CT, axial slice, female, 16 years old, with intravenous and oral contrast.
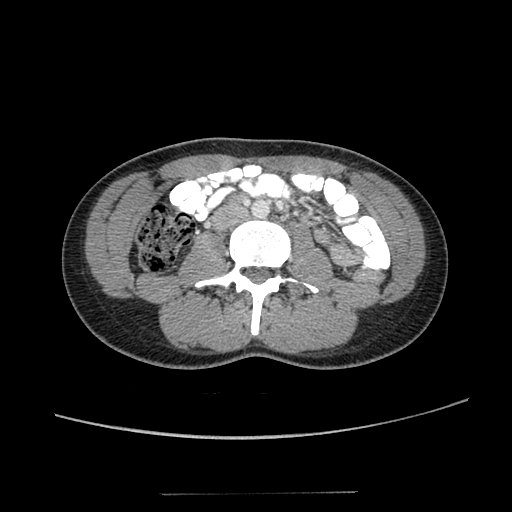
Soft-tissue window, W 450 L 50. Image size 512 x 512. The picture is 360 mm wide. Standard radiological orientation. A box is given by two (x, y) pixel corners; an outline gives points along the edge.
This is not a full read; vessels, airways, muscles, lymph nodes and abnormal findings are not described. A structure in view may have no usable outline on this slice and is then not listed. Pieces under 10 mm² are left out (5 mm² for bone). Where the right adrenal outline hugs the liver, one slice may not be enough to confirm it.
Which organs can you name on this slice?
Large intestine and small intestine.
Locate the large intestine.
Outline (162, 198) (165, 198) (173, 209) (190, 214) (196, 222) (196, 231) (186, 251) (169, 271) (162, 274) (150, 274) (143, 270) (139, 264) (139, 244) (135, 233) (150, 208); (354, 269)-(385, 285); 18.2 cm².
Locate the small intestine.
Outline (245, 163) (260, 164) (266, 171) (279, 176) (308, 173) (330, 176) (343, 183) (347, 193) (357, 200) (360, 214) (376, 221) (389, 253) (388, 267) (340, 265) (331, 257) (328, 248) (316, 240) (313, 229) (318, 225) (325, 227) (335, 242) (348, 240) (323, 192) (295, 190) (291, 195) (297, 204) (294, 207) (285, 198) (252, 196) (237, 191) (201, 222) (192, 212) (168, 200) (173, 184) (179, 179); 40.2 cm².
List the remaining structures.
Bones: outline (254, 220) (277, 224) (286, 232) (290, 241) (290, 256) (280, 266) (251, 265) (242, 266) (239, 269) (243, 276) (255, 284) (263, 283) (276, 276) (283, 280) (277, 291) (267, 294) (262, 302) (259, 329) (256, 335) (251, 332) (250, 327) (253, 304) (249, 291) (244, 289) (239, 292) (233, 281) (227, 285) (217, 283) (196, 286) (199, 281) (220, 277) (233, 270) (236, 263) (229, 253) (232, 232) (244, 222); (306, 284)-(318, 292)
Skin surface: outline (201, 138) (306, 140) (330, 144) (367, 156) (410, 183) (435, 213) (447, 248) (443, 295) (422, 333) (386, 357) (341, 369) (312, 369) (267, 357) (246, 357) (200, 369) (176, 369) (134, 359) (94, 335) (74, 309) (62, 273) (64, 235) (75, 208) (96, 182) (120, 164) (164, 146)